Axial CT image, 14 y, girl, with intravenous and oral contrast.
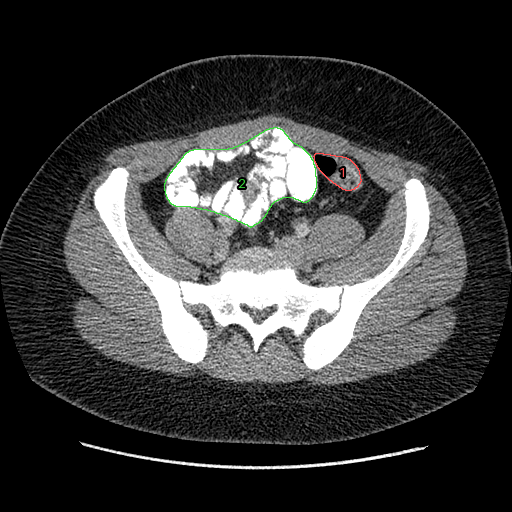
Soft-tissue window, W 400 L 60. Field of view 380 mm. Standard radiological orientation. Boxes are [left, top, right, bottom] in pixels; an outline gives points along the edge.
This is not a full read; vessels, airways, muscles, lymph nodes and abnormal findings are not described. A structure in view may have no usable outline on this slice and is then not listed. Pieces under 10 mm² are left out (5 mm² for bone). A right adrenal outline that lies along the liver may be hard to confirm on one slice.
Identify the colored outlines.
1: large intestine
2: small intestine
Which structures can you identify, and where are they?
[{"structure": "small intestine", "location": ["outline 273,127 282,129 313,160 316,188 308,201 283,197 275,201 262,220 251,227 213,211 175,206 169,202 164,190 165,180 186,152 232,148"]},
{"structure": "large intestine", "location": ["[313, 153, 361, 190]"]},
{"structure": "bones", "location": ["outline 118,167 128,173 124,215 130,240 150,267 178,283 184,281 207,286 219,282 220,277 232,269 257,274 287,267 294,271 298,281 315,288 352,286 372,279 393,261 402,243 406,221 405,184 412,178 419,180 425,191 428,229 411,257 369,299 355,323 354,336 329,363 318,369 308,367 303,359 303,348 317,328 334,318 338,308 332,313 323,308 314,310 300,334 286,326 275,329 255,350 253,338 244,326 236,322 224,326 216,321 204,303 191,304 183,300 183,307 198,321 207,338 205,355 193,363 182,359 172,348 161,325 161,312 155,296 127,261 96,208 95,192 with a hole 240,303 260,309 276,303 278,310 261,324 256,324 240,309"]},
{"structure": "skin surface", "location": ["outline 231,54 321,56 371,66 394,76 426,97 472,141 491,175 510,231 511,272 510,293 497,338 479,379 467,394 432,413 379,433 314,445 276,445 190,441 120,427 61,401 34,381 18,349 1,293 1,230 19,197 57,146 97,110 165,70 202,58"]}]